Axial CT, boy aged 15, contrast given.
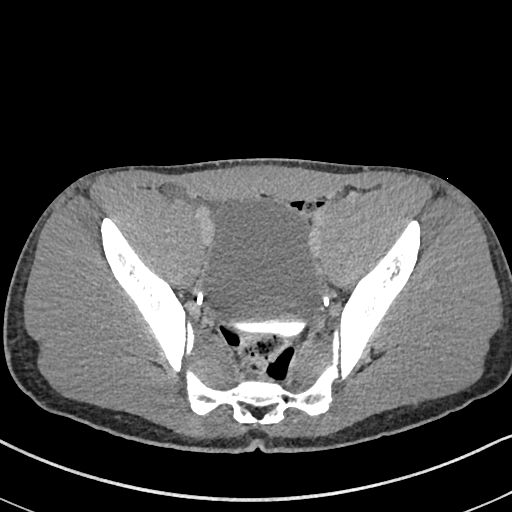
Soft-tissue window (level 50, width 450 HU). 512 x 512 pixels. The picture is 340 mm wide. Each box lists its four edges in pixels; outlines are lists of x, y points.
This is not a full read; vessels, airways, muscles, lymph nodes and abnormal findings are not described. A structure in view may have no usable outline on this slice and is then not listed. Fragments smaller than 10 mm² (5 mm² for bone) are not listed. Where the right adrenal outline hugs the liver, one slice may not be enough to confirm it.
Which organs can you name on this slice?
Small intestine, large intestine, urinary bladder and rectum.
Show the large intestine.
Outline (219, 323) (242, 334) (283, 338) (286, 341) (275, 350) (250, 360) (246, 364) (245, 369) (243, 369) (237, 352) (230, 348) (220, 336) (217, 328) (217, 325); left=289, top=199, right=325, bottom=213.
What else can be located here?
- Small intestine: left=211, top=201, right=219, bottom=208
- Urinary bladder: outline (260, 197) (291, 207) (305, 216) (310, 224) (311, 252) (321, 283) (321, 298) (309, 327) (293, 337) (238, 331) (216, 317) (205, 299) (204, 280) (218, 213) (237, 200)
- Rectum: left=247, top=342, right=295, bottom=383
- Bones: outline (105, 218) (115, 224) (143, 263) (168, 284) (183, 308) (185, 327) (190, 324) (193, 343) (189, 353) (186, 352) (187, 343) (184, 344) (178, 371) (170, 365) (159, 342) (150, 331) (149, 324) (111, 270) (102, 243) (101, 224); outline (413, 220) (420, 228) (413, 269) (344, 378) (341, 375) (341, 349) (337, 349) (337, 377) (331, 382) (331, 401) (324, 412) (310, 415) (297, 407) (287, 407) (277, 423) (262, 424) (259, 421) (275, 410) (277, 402) (255, 405) (238, 400) (236, 403) (241, 413) (245, 415) (248, 412) (257, 420) (250, 423) (239, 422) (233, 416) (234, 409) (229, 403) (220, 403) (202, 415) (191, 408) (186, 377) (189, 371) (205, 386) (219, 391) (231, 390) (246, 381) (277, 384) (294, 395) (308, 390) (333, 363) (334, 333) (337, 331) (340, 337) (341, 314) (358, 282) (378, 264)
- Skin surface: outline (234, 158) (296, 158) (336, 164) (395, 166) (432, 174) (460, 190) (485, 216) (510, 263) (510, 379) (491, 394) (419, 427) (347, 447) (305, 453) (196, 453) (156, 447) (93, 429) (52, 413) (34, 402) (13, 379) (2, 353) (1, 313) (22, 248) (47, 207) (72, 183) (99, 170) (120, 166) (172, 167)